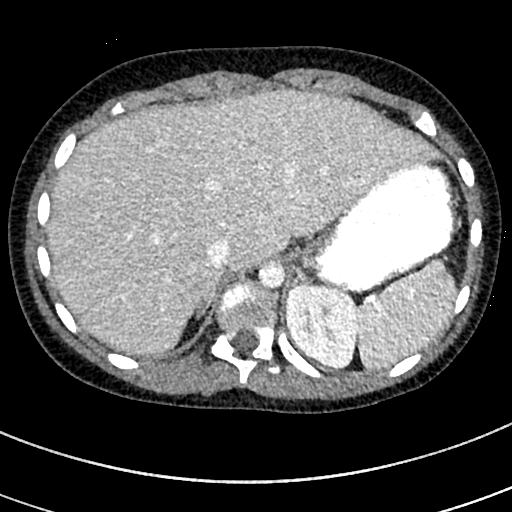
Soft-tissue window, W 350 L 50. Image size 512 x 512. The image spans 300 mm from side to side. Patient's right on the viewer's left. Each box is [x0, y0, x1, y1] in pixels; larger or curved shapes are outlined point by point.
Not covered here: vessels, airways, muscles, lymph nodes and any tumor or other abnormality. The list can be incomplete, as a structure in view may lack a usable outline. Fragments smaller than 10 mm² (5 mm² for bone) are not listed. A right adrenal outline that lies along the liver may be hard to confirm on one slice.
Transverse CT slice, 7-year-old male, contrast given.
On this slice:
Liver: outline 276,89 322,92 365,106 422,140 439,157 412,161 392,170 323,227 291,240 272,255 235,270 214,266 175,345 163,354 150,357 132,355 87,332 62,299 48,241 54,189 75,147 103,124 141,108 210,105
Right adrenal gland: outline 218,267 223,270 223,273 221,275 207,309 197,321 195,318 195,314 198,303 213,272
Spinal canal: [229, 328, 259, 352]
Left kidney: outline 303,285 334,288 346,293 354,301 356,342 352,359 345,366 335,368 320,363 305,353 291,337 286,322 287,295 292,288
Left adrenal gland: [291, 266, 314, 284]
Stomach: outline 420,162 441,165 455,189 458,218 450,245 431,259 365,291 349,292 320,280 313,271 312,257 323,237 375,185 392,173
Spleen: outline 438,258 443,260 457,284 457,293 444,323 418,351 388,368 366,370 358,353 358,307 394,282
Bones: [37, 193, 49, 224]; [37, 247, 50, 275]; outline 71,134 75,138 73,149 64,163 57,167 55,164 55,157 57,151 64,140; [56, 304, 76, 331]; [108, 354, 137, 368]; [112, 103, 123, 113]; outline 220,336 226,337 228,343 233,349 231,354 233,357 243,361 250,360 255,362 255,365 248,373 246,380 244,382 240,381 240,370 236,365 226,359 218,357 212,352 212,347; outline 237,286 246,286 249,295 244,297 231,307 227,306 222,309 225,294 228,291 232,292; [253, 327, 273, 359]; [269, 367, 279, 373]; outline 282,333 285,335 288,343 292,348 319,374 319,376 315,377 303,372 286,358 279,343 279,338; outline 416,354 419,355 419,359 409,369 396,376 390,375 390,372 397,364 406,358; [416, 112, 435, 135]; [455, 286, 469, 312]; [458, 159, 473, 185]; [470, 220, 481, 245]
Skin surface: outline 233,46 329,46 397,62 437,88 460,113 481,144 493,170 501,210 501,238 493,286 481,319 467,343 439,374 417,389 373,405 334,413 161,405 120,397 80,381 46,353 31,331 20,307 10,268 8,213 18,168 35,136 75,92 118,64 159,52